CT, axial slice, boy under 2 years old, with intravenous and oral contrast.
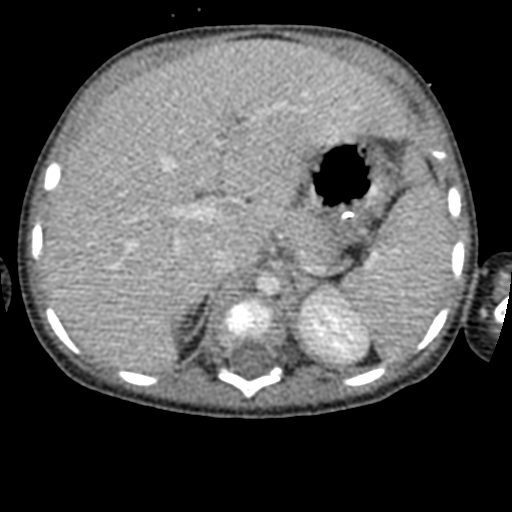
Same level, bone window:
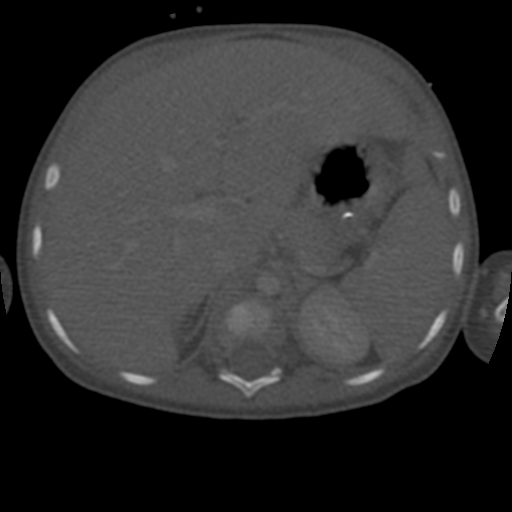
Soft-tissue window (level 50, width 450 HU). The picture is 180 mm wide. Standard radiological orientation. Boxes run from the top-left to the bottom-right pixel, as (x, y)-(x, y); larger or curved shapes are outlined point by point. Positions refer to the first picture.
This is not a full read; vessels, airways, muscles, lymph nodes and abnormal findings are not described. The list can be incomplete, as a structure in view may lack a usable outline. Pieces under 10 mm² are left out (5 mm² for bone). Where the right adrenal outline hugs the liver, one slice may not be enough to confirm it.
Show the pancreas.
At (282, 212)-(340, 265); about 2.6 cm² on this slice.
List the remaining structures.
Liver: outline (244, 39) (307, 44) (371, 70) (396, 90) (418, 121) (423, 135) (418, 139) (394, 140) (360, 133) (337, 139) (321, 148) (307, 164) (295, 196) (281, 214) (278, 228) (265, 246) (177, 316) (172, 335) (178, 359) (172, 367) (158, 372) (141, 372) (99, 365) (79, 348) (59, 321) (46, 295) (40, 269) (46, 216) (70, 147) (91, 112) (124, 82) (194, 50); about 85.2 cm² on this slice
Right adrenal gland: outline (216, 288) (217, 291) (211, 302) (206, 318) (201, 328) (191, 340) (184, 342) (186, 337) (195, 329) (206, 305) (208, 297) (206, 296) (203, 299) (195, 313) (191, 325) (186, 328) (183, 328) (181, 326) (181, 319) (184, 312) (190, 306)
Spinal canal: (224, 338)-(274, 380)
Left adrenal gland: (296, 276)-(318, 295)
Left kidney: outline (328, 282) (340, 291) (369, 332) (370, 344) (367, 355) (359, 362) (348, 365) (327, 363) (311, 353) (298, 335) (297, 316) (303, 299) (316, 287); about 5.4 cm² on this slice
Stomach: outline (356, 135) (372, 138) (388, 156) (392, 169) (391, 193) (374, 220) (334, 239) (308, 201) (304, 177) (309, 164) (322, 149); about 8.4 cm² on this slice
Spleen: outline (407, 143) (419, 150) (445, 189) (447, 213) (457, 227) (457, 239) (450, 255) (451, 281) (445, 302) (417, 345) (392, 359) (383, 360) (369, 327) (340, 288) (339, 281) (362, 264) (380, 227) (402, 195) (400, 172); about 17.0 cm² on this slice
Skeleton: (32, 223)-(42, 258); (44, 163)-(60, 189); outline (49, 308) (53, 311) (59, 323) (67, 334) (68, 338) (78, 350) (77, 352) (75, 352) (66, 345) (54, 331) (48, 320) (46, 312); (119, 371)-(155, 385); (219, 368)-(281, 396); (226, 301)-(269, 334); (345, 368)-(384, 385); outline (442, 310) (447, 310) (447, 313) (445, 320) (439, 331) (426, 345) (421, 348) (418, 348) (418, 345) (423, 340) (435, 317); (448, 188)-(460, 216); (452, 242)-(464, 277); (494, 298)-(507, 321)
Outer skin contour: outline (246, 23) (308, 24) (354, 32) (397, 53) (427, 83) (449, 122) (469, 181) (479, 232) (477, 263) (481, 265) (500, 251) (510, 251) (511, 282) (507, 304) (510, 312) (493, 341) (487, 360) (469, 347) (465, 333) (460, 329) (448, 355) (429, 374) (378, 401) (315, 415) (230, 418) (168, 411) (101, 393) (71, 378) (46, 352) (26, 315) (23, 297) (18, 290) (11, 292) (1, 285) (0, 271) (4, 263) (11, 270) (17, 267) (15, 244) (22, 201) (36, 160) (58, 118) (90, 75) (126, 47) (157, 34) (187, 27)